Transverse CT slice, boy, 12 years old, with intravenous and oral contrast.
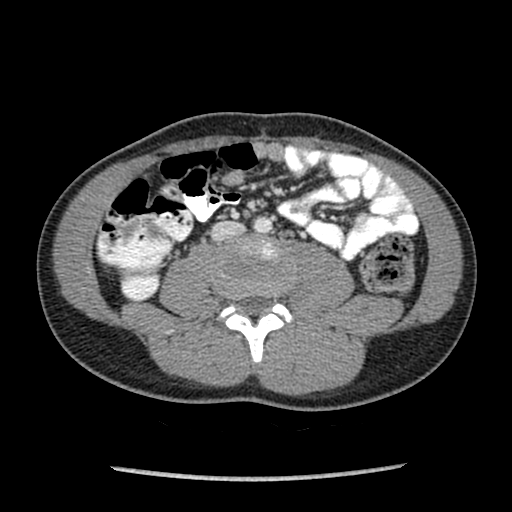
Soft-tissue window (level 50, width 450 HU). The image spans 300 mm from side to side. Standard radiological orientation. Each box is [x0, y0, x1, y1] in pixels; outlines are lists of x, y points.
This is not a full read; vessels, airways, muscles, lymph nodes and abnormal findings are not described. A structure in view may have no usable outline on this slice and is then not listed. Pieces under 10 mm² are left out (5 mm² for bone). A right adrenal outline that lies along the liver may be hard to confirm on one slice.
Outlined structures:
The large intestine is at outline 142,176 150,182 150,198 164,184 175,185 192,216 193,226 188,237 176,242 163,259 156,293 136,303 123,297 120,276 102,267 94,252 106,209 130,181; outline 394,233 406,236 413,245 413,286 406,293 370,293 363,285 359,265 375,246. The small intestine is at outline 242,141 274,142 367,160 392,178 405,193 417,216 417,232 412,235 397,231 386,233 346,261 276,208 285,200 332,182 334,178 328,165 322,162 297,179 285,164 268,159 263,159 246,172 247,181 243,185 225,187 243,193 237,205 220,205 205,221 199,221 177,185 160,177 158,163 168,156 with a hole 360,196 369,199 370,208 359,211 348,230 338,224 318,220 312,213 312,208 321,201 344,203. Skeleton at [221, 306, 235, 317]; outline 276,304 282,305 290,314 291,319 286,321 283,315 278,313 275,314 283,322 283,325 277,329 270,330 265,335 262,342 262,356 261,359 256,362 253,360 249,343 246,337 239,330 229,328 226,325 225,321 230,316 237,314 246,317 251,325 255,327 264,316 270,313 275,313 272,311 272,308. Outer skin contour at outline 212,112 306,112 342,120 411,157 452,196 473,239 477,264 475,294 458,341 430,374 393,395 332,411 296,411 247,401 180,403 118,387 84,368 61,346 44,315 36,277 38,243 53,205 75,178 107,155 169,124.